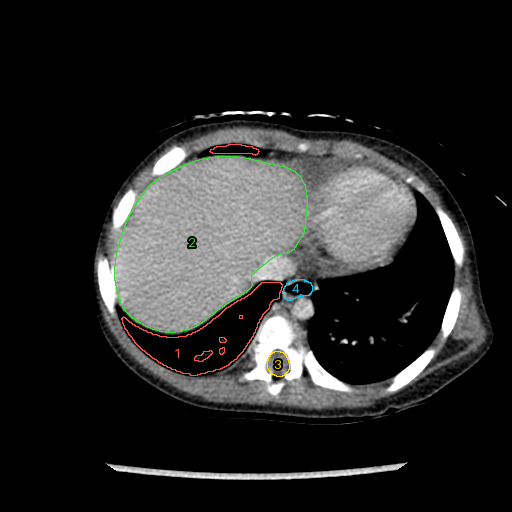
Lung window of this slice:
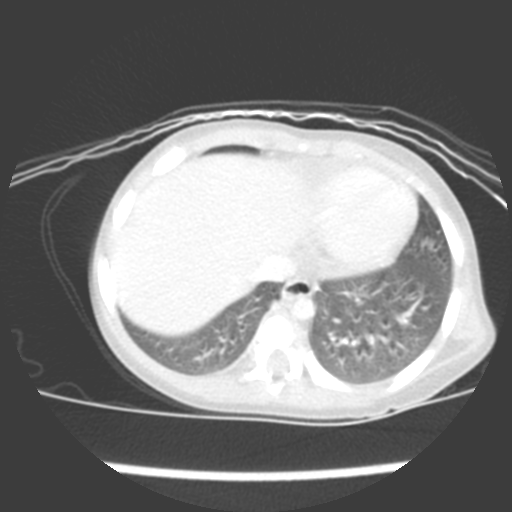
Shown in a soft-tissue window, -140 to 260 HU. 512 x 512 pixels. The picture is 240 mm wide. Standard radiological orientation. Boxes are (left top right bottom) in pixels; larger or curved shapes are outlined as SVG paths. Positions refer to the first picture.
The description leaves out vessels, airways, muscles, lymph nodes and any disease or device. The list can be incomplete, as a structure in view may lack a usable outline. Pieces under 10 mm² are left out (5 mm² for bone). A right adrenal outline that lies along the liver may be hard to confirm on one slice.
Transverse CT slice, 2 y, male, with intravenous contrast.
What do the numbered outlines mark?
1: right lung
2: liver
3: spinal canal
4: esophagus
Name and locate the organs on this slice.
| Structure | Location |
|---|---|
| Liver | outline M215 156L250 158L295 171L305 184L307 196L303 235L294 249L276 255L260 267L251 276L252 285L246 292L198 325L175 332L152 329L132 318L118 298L114 265L124 225L134 205L152 182L184 164Z |
| Right lung | outline M261 282H280L282 287L279 298L270 303L243 351L220 369L197 375L171 369L142 350L122 323L123 316L153 334L185 336L204 326Z; (209 144 259 155) |
| Spinal canal | outline M274 351L283 352L286 355L289 362V369L282 376H276L272 374L267 368L268 357Z |
| Esophagus | outline M295 279H304L310 282L312 285V291L309 295H303L291 300H287L283 297V288L286 283Z |
| Left lung | outline M419 196L435 213L451 255V290L439 328L427 346L397 372L364 383L342 379L318 360L310 344V328L316 314L313 296L325 280L361 276L392 264L416 225Z with a hole M418 299L420 302L408 323L400 324L395 317Z with a hole M329 331L337 337L349 339L351 334L360 342L355 346H335L329 339Z with a hole M367 333L383 335L388 342L385 344L379 340L371 346L365 339Z |
| Heart | outline M349 164H366L386 172L410 190L416 204L413 225L399 246L384 259L355 268L343 267L327 259L315 247L311 231V205L316 188L332 172Z |
| Bones | outline M100 260L102 262L106 260L110 270L113 267V281L115 285L116 296L111 311L106 305L100 291V284L98 280V265Z; (113 191 135 227); outline M176 147L181 148L183 150L185 154L183 158L171 169L160 174H155L153 172L154 166L157 161Z; outline M275 316L284 319L290 327L292 338L287 347L296 351L302 349L306 354L311 352L317 363L346 388L344 390L316 384L303 360L301 361V373L299 376L290 380L287 379L285 375L290 372V361L288 355L278 347L269 354L265 362L266 371L271 373L268 382L260 379L245 378L246 374L258 366L255 360L256 352L254 348L260 343L257 336L261 327L267 320Z; (268 384 282 395); outline M427 351H431L433 355L423 369L406 384L395 390H391L390 387L394 383L399 373Z; outline M439 211L449 218L457 232L463 248L462 260L460 262L456 260L452 253L442 225Z; outline M456 290L460 294L458 314L452 329L445 335L443 330V319L450 298Z |
| Skin surface | outline M235 118L370 134L406 148L427 163L458 204L473 241L481 292L492 332L489 346L481 358L426 400L367 418L316 419L203 409L164 393L134 372L106 338L93 301V259L104 218L123 182L157 145L188 127Z |